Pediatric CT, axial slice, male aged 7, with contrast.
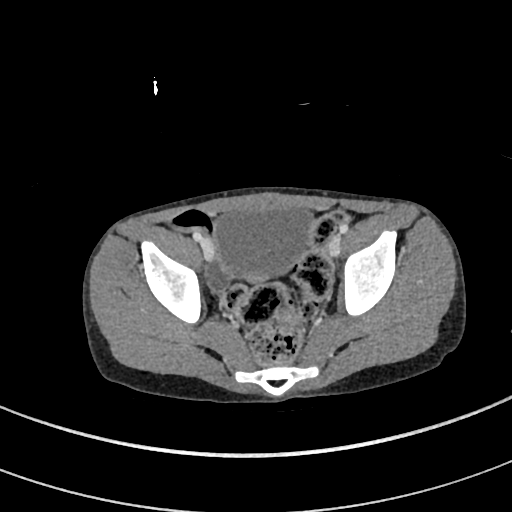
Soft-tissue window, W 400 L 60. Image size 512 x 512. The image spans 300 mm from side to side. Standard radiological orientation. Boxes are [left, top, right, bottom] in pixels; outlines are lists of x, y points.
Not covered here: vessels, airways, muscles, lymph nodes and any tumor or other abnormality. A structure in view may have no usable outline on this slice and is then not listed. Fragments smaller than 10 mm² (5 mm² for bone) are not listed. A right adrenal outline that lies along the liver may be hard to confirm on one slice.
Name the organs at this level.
Small intestine, large intestine, urinary bladder and rectum.
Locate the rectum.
Outline 274,323 286,324 298,328 302,335 301,345 291,362 281,365 261,366 252,356 248,344 248,337 251,331 257,326.
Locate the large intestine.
Outline 338,209 343,210 347,218 327,244 327,252 334,265 333,280 325,298 319,303 315,317 307,326 283,322 246,326 225,308 222,294 228,286 237,283 252,286 248,278 270,277 285,271 308,247 315,221 321,215.
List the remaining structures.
- Small intestine: outline 188,208 197,208 210,216 212,219 214,242 212,242 208,236 199,231 181,232 170,226 170,219 176,214; outline 215,255 223,269 230,276 229,283 220,291 212,290 205,280 205,268
- Urinary bladder: outline 284,206 302,208 313,218 309,241 299,256 285,269 274,274 239,276 227,271 216,248 214,226 218,217 235,209
- Bones: outline 144,241 151,242 169,258 194,272 200,294 200,313 196,321 190,323 179,318 153,294 144,272 141,248; outline 274,367 294,367 303,369 315,367 318,371 315,376 305,377 296,381 289,388 278,395 268,392 257,383 251,381 242,382 236,379 236,372 252,373 with a hole 270,377 275,379 287,379 280,387 273,387 267,381; outline 384,231 396,233 394,274 385,293 376,303 363,313 352,315 347,311 345,305 345,264 352,254 371,245
- Skin surface: outline 254,186 317,188 400,198 428,209 451,235 463,269 465,326 457,345 433,369 404,381 347,395 294,399 274,404 236,405 170,399 141,393 107,379 90,352 82,311 84,272 103,234 120,219 140,210 212,192